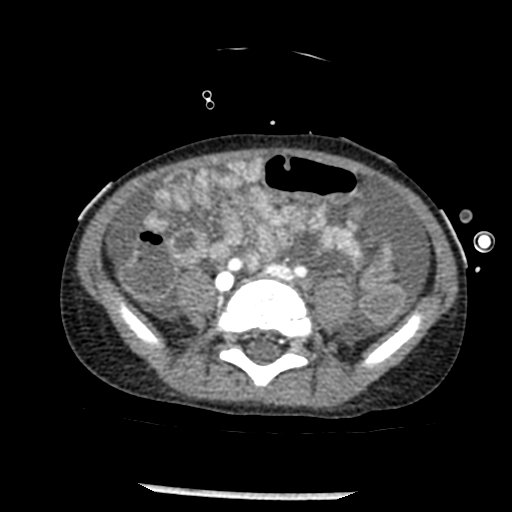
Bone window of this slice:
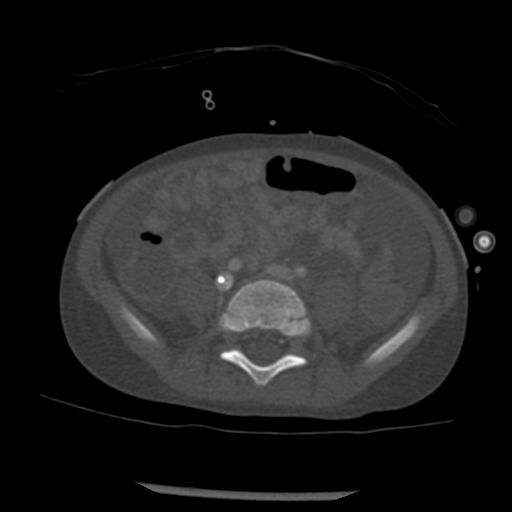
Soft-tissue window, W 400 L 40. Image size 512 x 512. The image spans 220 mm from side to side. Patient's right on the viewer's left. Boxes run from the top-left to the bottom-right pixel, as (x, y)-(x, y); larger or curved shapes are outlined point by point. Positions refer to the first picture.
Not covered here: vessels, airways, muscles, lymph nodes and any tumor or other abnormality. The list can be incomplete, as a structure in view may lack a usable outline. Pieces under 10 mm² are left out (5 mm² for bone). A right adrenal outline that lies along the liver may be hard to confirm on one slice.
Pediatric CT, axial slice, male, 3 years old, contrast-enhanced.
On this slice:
| Structure | Location |
|---|---|
| Large intestine | outline (142, 228) (153, 228) (163, 235) (177, 264) (178, 278) (174, 287) (163, 299) (157, 302) (142, 301) (131, 295) (121, 285) (117, 275) (118, 266) (129, 258) (138, 231); outline (273, 153) (293, 154) (346, 166) (353, 170) (358, 178) (357, 190) (352, 198) (341, 204) (325, 200) (312, 203) (292, 198) (280, 202) (273, 201) (267, 194) (262, 179) (264, 163); (348, 201)-(364, 220); (358, 250)-(405, 325) |
| Small intestine | outline (255, 157) (262, 158) (259, 185) (275, 208) (289, 203) (307, 206) (326, 203) (325, 219) (330, 225) (344, 226) (347, 220) (357, 224) (354, 236) (364, 253) (359, 270) (342, 251) (329, 249) (319, 253) (316, 249) (320, 237) (318, 231) (296, 233) (291, 247) (281, 249) (251, 273) (242, 259) (246, 249) (244, 245) (231, 245) (230, 256) (221, 263) (203, 258) (191, 265) (180, 264) (170, 243) (170, 235) (193, 226) (203, 230) (211, 242) (218, 241) (222, 230) (217, 205) (206, 207) (194, 203) (186, 211) (171, 208) (166, 212) (170, 223) (163, 231) (144, 223) (144, 218) (155, 206) (154, 195) (168, 173) (178, 169) (195, 173) (201, 167) (226, 172) (228, 161) (247, 161); (364, 235)-(392, 259) |
| Bones | outline (122, 305) (150, 331) (157, 340) (156, 342) (146, 341) (138, 336) (123, 317) (121, 312); outline (262, 279) (275, 280) (295, 291) (303, 302) (305, 316) (310, 322) (310, 331) (307, 334) (288, 336) (274, 328) (251, 327) (238, 332) (220, 328) (218, 324) (220, 317) (226, 311) (234, 294) (243, 285); outline (232, 348) (240, 350) (248, 359) (259, 366) (271, 364) (287, 353) (293, 353) (302, 356) (307, 361) (301, 366) (291, 367) (280, 371) (265, 385) (257, 385) (247, 372) (241, 367) (220, 357) (220, 353) (222, 351); outline (415, 315) (419, 316) (418, 326) (414, 333) (406, 341) (381, 361) (371, 364) (366, 363) (366, 360) (371, 353) (399, 331) |
| Skin surface | outline (232, 134) (311, 134) (353, 141) (394, 162) (441, 208) (458, 219) (467, 259) (465, 327) (451, 368) (428, 394) (402, 407) (347, 419) (231, 415) (126, 393) (98, 378) (76, 356) (64, 331) (60, 286) (66, 253) (85, 207) (110, 182) (155, 156) (192, 142) |